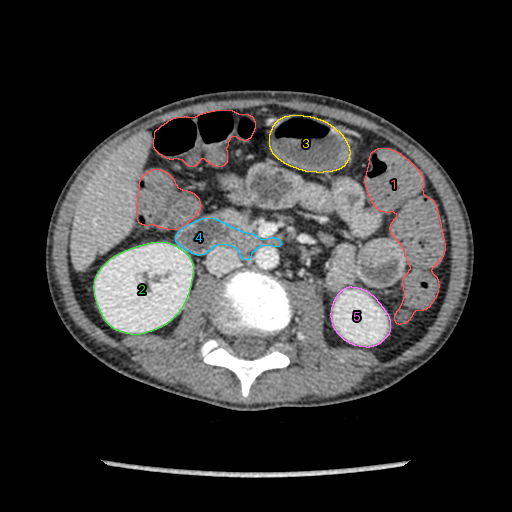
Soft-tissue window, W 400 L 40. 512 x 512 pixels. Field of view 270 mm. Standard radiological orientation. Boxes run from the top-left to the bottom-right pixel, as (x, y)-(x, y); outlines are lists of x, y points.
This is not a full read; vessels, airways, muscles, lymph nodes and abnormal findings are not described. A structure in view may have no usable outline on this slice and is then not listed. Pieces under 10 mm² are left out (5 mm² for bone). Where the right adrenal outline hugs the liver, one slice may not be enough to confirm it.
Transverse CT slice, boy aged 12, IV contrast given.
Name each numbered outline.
1: large intestine
2: right kidney
3: stomach
4: duodenum
5: left kidney
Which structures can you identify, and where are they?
| Organ or tissue | Where |
|---|---|
| Liver | outline (144, 130) (151, 135) (151, 145) (137, 179) (131, 230) (89, 267) (80, 271) (72, 261) (70, 249) (71, 227) (78, 201) (104, 161) (123, 142) |
| Right kidney | outline (151, 242) (173, 244) (189, 256) (193, 265) (189, 293) (179, 312) (161, 327) (140, 334) (116, 330) (105, 321) (98, 308) (94, 279) (113, 256) |
| Large intestine | outline (152, 169) (167, 172) (179, 188) (190, 191) (199, 198) (201, 205) (199, 211) (186, 224) (177, 229) (167, 229) (153, 224) (144, 225) (137, 220) (136, 206) (139, 181) (144, 174); outline (214, 110) (232, 110) (239, 114) (248, 114) (255, 121) (255, 128) (250, 138) (246, 140) (235, 136) (230, 138) (226, 148) (227, 162) (224, 165) (215, 166) (202, 158) (196, 165) (189, 166) (181, 159) (166, 158) (154, 149) (154, 131) (168, 120) (175, 117) (194, 117); outline (377, 148) (400, 153) (419, 170) (423, 177) (423, 193) (436, 205) (445, 243) (442, 258) (431, 270) (439, 281) (436, 297) (429, 307) (416, 310) (407, 322) (400, 324) (395, 322) (394, 314) (404, 296) (402, 279) (410, 267) (401, 245) (389, 229) (396, 214) (378, 210) (365, 186) (368, 159) |
| Duodenum | outline (202, 218) (214, 218) (243, 232) (254, 234) (261, 239) (274, 237) (279, 239) (281, 244) (279, 246) (261, 245) (246, 260) (240, 256) (234, 247) (226, 244) (218, 244) (206, 253) (197, 255) (180, 246) (175, 241) (175, 237) (182, 227) |
| Pancreas | outline (222, 208) (232, 208) (242, 214) (252, 225) (251, 230) (247, 231) (222, 219) (214, 217) (213, 214) |
| Small intestine | outline (256, 162) (281, 166) (325, 188) (334, 175) (346, 176) (358, 183) (365, 195) (364, 206) (374, 209) (383, 220) (370, 235) (390, 238) (397, 244) (405, 262) (401, 277) (386, 287) (372, 287) (355, 281) (333, 293) (327, 292) (325, 280) (332, 251) (340, 243) (359, 245) (361, 241) (352, 235) (337, 213) (318, 213) (300, 204) (268, 209) (229, 201) (215, 175) (233, 173) (242, 178) |
| Stomach | outline (289, 115) (314, 117) (327, 122) (339, 131) (350, 150) (345, 165) (332, 171) (316, 172) (298, 169) (278, 159) (270, 149) (269, 134) (278, 119) |
| Left kidney | outline (349, 286) (369, 292) (388, 314) (390, 331) (380, 343) (369, 347) (354, 345) (344, 340) (334, 329) (330, 317) (333, 301) (342, 289) |
| Skeleton | outline (211, 340) (213, 340) (230, 355) (238, 359) (246, 361) (258, 360) (274, 351) (277, 351) (285, 355) (289, 362) (284, 367) (266, 369) (258, 374) (251, 383) (248, 393) (245, 396) (242, 393) (241, 381) (235, 372) (224, 366) (212, 365) (204, 361) (205, 357) (203, 355) (202, 348); outline (244, 272) (253, 272) (266, 276) (274, 280) (283, 289) (289, 306) (289, 319) (283, 327) (264, 330) (241, 323) (240, 312) (233, 305) (233, 300) (225, 294) (227, 284) (232, 278) |
| Outer skin contour | outline (237, 90) (308, 92) (360, 106) (391, 122) (417, 141) (442, 166) (459, 192) (473, 239) (473, 268) (465, 305) (440, 349) (420, 367) (386, 389) (352, 401) (318, 407) (264, 411) (226, 409) (169, 393) (108, 367) (77, 342) (54, 306) (46, 273) (48, 228) (58, 197) (77, 166) (108, 136) (145, 114) (187, 98) |